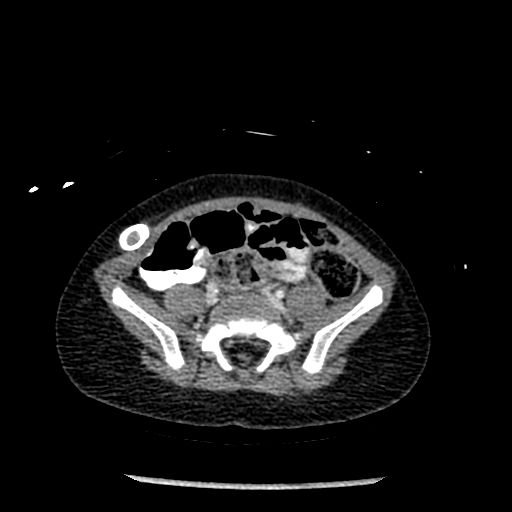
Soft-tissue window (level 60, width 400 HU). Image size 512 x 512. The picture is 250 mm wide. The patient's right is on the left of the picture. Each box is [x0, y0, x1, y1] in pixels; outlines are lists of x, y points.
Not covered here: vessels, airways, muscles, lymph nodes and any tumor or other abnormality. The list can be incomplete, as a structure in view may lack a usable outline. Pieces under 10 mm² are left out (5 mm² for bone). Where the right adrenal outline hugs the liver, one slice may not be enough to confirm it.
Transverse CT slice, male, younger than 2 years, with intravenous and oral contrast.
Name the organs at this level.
Small intestine and large intestine.
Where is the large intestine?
At [209, 249, 266, 294]; [306, 247, 361, 301].
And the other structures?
Small intestine: outline 245,200 261,207 326,222 349,250 344,252 323,245 310,248 305,256 307,280 300,284 269,280 247,248 233,249 216,256 209,263 206,276 194,284 178,282 157,291 141,280 138,263 167,221 217,208 230,208
Bones: outline 117,287 120,288 136,305 146,313 173,331 183,359 183,363 180,367 175,369 166,361 165,352 159,338 143,320 125,308 116,305 112,301 112,293; outline 243,318 251,321 264,320 268,325 278,325 293,339 295,345 289,351 277,354 263,370 258,371 257,368 267,355 271,344 266,339 257,336 254,332 249,334 234,333 223,337 218,342 222,355 231,367 229,370 224,369 213,352 202,349 202,342 197,338 200,337 203,339 216,324 227,326 230,321 237,321; outline 375,285 381,289 381,302 350,321 337,333 327,348 323,362 318,371 310,373 304,369 302,366 310,352 316,333 353,309
Skin surface: outline 221,172 275,175 313,186 357,215 393,251 409,274 430,331 429,353 423,371 401,399 375,413 342,423 255,430 183,425 129,413 92,399 72,383 58,355 56,313 62,292 87,248 112,221 150,195 187,178